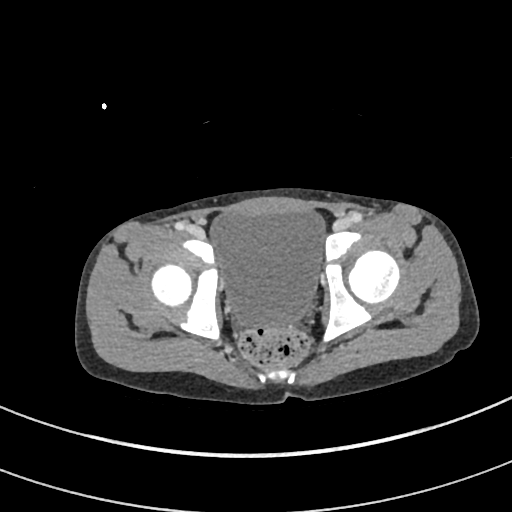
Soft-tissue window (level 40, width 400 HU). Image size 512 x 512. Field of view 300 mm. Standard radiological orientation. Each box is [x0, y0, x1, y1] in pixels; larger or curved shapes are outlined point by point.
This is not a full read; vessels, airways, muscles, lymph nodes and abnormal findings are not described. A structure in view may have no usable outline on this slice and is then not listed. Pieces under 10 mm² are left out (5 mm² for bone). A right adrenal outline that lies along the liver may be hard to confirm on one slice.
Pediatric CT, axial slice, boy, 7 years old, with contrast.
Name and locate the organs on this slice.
Head of the right femur: [151, 265, 191, 305]
Bladder: outline 291,209 313,210 324,222 314,296 306,311 293,321 246,325 237,318 230,303 212,246 212,223 224,213
Rectum: outline 272,326 295,328 306,333 310,340 307,353 296,363 280,368 258,367 248,362 238,347 240,334 245,330
Head of the left femur: [349, 251, 399, 302]
Remaining bones: [181, 268, 218, 339]; [184, 240, 213, 263]; outline 329,264 337,264 340,267 343,286 354,301 369,314 370,318 331,339 325,340 324,336 330,318 330,291 326,275 326,267; [326, 232, 360, 260]
Body surface (skin): outline 268,188 310,188 382,198 410,204 436,216 456,239 469,273 479,316 473,340 442,366 399,383 331,399 292,399 272,405 239,405 146,393 90,374 76,351 74,323 82,271 96,244 116,226 146,212 229,192